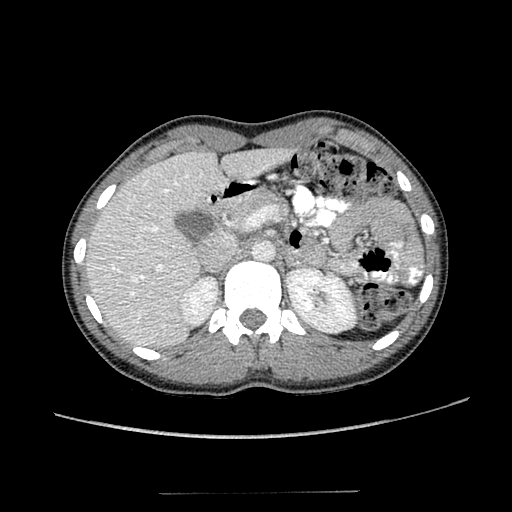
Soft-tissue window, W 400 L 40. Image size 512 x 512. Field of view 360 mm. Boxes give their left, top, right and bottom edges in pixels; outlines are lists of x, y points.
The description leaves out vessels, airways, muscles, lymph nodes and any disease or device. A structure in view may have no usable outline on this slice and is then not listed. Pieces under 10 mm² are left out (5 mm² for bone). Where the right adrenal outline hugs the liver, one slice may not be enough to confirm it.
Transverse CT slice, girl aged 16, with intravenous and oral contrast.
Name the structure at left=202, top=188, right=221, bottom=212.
Duodenum.
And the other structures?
Liver: outline (282, 147) (296, 149) (276, 163) (234, 176) (207, 189) (196, 204) (180, 208) (171, 216) (173, 227) (190, 244) (199, 263) (197, 276) (177, 301) (187, 326) (185, 339) (175, 345) (156, 347) (137, 345) (119, 336) (96, 302) (86, 259) (93, 230) (113, 197) (135, 175) (174, 156) (206, 150) (212, 151) (219, 160) (236, 152)
Gallbladder: left=174, top=207, right=222, bottom=245
Right kidney: left=179, top=275, right=218, bottom=328
Stomach: left=220, top=176, right=265, bottom=205
Pancreas: outline (267, 192) (274, 194) (276, 196) (275, 199) (261, 205) (242, 217) (232, 216) (231, 210) (233, 208) (240, 206)
Spinal canal: left=241, top=309, right=264, bottom=329
Large intestine: outline (318, 140) (331, 142) (347, 154) (361, 156) (382, 167) (395, 181) (397, 193) (382, 198) (363, 197) (349, 201) (321, 195) (299, 181) (293, 181) (282, 192) (276, 191) (274, 182) (284, 175) (284, 162); left=355, top=282, right=412, bottom=329
Small intestine: outline (299, 184) (316, 197) (343, 201) (401, 201) (413, 216) (425, 256) (425, 270) (419, 283) (407, 287) (383, 280) (356, 281) (312, 265) (286, 264) (281, 255) (281, 245) (294, 216) (292, 195)
Left kidney: outline (300, 267) (316, 268) (344, 281) (351, 293) (357, 315) (356, 323) (352, 328) (339, 333) (326, 333) (312, 327) (298, 315) (290, 302) (286, 273)
Bones: left=74, top=239, right=86, bottom=262; outline (88, 295) (94, 300) (100, 311) (102, 318) (100, 322) (93, 316) (87, 306) (86, 297); outline (112, 185) (115, 186) (115, 189) (107, 203) (103, 207) (98, 208) (97, 202) (99, 197) (106, 188); left=133, top=346, right=160, bottom=360; outline (244, 261) (261, 262) (276, 271) (281, 289) (278, 309) (291, 310) (302, 327) (303, 334) (291, 332) (285, 327) (274, 342) (269, 340) (267, 332) (257, 334) (256, 330) (265, 322) (267, 316) (256, 307) (246, 308) (239, 315) (241, 324) (252, 332) (243, 333) (235, 344) (222, 331) (223, 325) (214, 332) (209, 330) (212, 314) (220, 308) (226, 311) (229, 309) (224, 301) (225, 278) (228, 272) (233, 266); outline (393, 331) (396, 331) (398, 335) (389, 345) (381, 349) (375, 349) (373, 347) (373, 345) (379, 339); left=397, top=171, right=411, bottom=191; outline (429, 275) (432, 277) (433, 281) (432, 288) (425, 301) (422, 302) (419, 298) (420, 293) (425, 279); left=420, top=214, right=433, bottom=233
Skin surface: outline (310, 110) (340, 112) (374, 128) (414, 166) (437, 201) (447, 234) (447, 279) (439, 310) (421, 342) (395, 368) (370, 383) (313, 395) (296, 395) (264, 387) (220, 397) (208, 394) (169, 395) (142, 385) (113, 368) (78, 327) (68, 306) (62, 280) (66, 231) (87, 190) (133, 142) (170, 120) (201, 114) (239, 122) (263, 122)